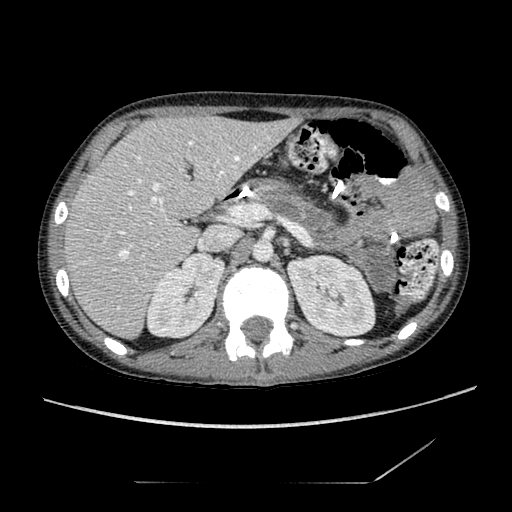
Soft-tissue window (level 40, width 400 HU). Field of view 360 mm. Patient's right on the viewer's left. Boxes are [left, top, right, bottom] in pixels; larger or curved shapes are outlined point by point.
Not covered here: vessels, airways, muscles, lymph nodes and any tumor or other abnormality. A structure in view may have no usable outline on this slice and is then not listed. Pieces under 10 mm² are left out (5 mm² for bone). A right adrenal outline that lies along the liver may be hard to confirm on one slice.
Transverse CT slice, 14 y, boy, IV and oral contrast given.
Outlined structures:
- Spinal canal: [242, 316, 270, 339]
- Liver: outline 200,116 250,122 293,117 302,117 303,120 249,166 219,198 214,199 208,209 179,220 183,227 198,231 197,239 190,251 166,270 155,284 140,333 133,339 125,339 93,321 74,294 65,255 66,227 74,198 82,182 105,154 141,123 157,118
- Spleen: [395, 297, 409, 313]
- Stomach: [240, 178, 289, 201]
- Pancreas: outline 285,194 299,194 321,207 325,211 327,224 347,248 358,253 373,250 386,252 395,267 395,280 392,287 383,292 375,290 366,274 355,263 311,243 305,229 262,203 263,200 275,199
- Duodenum: outline 236,185 238,185 238,196 243,202 239,204 221,204 220,200
- Small intestine: outline 339,118 365,120 384,131 400,147 420,173 435,206 438,219 429,233 381,247 359,249 345,243 336,232 335,225 346,212 332,202 328,177 338,157 339,147 320,130 317,122
- Large intestine: [280, 120, 338, 175]; [389, 236, 439, 298]
- Right kidney: outline 197,253 207,253 214,260 220,259 224,262 210,314 197,329 183,337 152,334 147,327 147,312 159,281 170,269 179,268 188,256
- Left kidney: outline 313,255 339,258 362,274 374,305 374,324 370,330 359,335 338,337 317,329 308,321 288,275 287,264 291,260
- Bones: [55, 202, 67, 223]; [56, 269, 68, 295]; outline 106,338 110,338 120,343 126,349 125,353 117,354 112,351 105,344 104,340; outline 253,267 269,269 285,284 288,299 284,325 292,338 292,343 288,353 279,351 265,357 263,350 270,340 269,334 273,329 273,322 268,317 254,314 246,318 239,328 246,344 255,353 253,357 243,355 232,360 225,342 230,331 230,322 224,311 224,290 236,273 244,268; [345, 339, 362, 345]; [398, 322, 416, 339]; [436, 192, 449, 210]; [440, 250, 453, 275]
- Skin surface: outline 205,91 358,98 389,106 404,114 420,129 455,183 469,234 469,265 459,300 442,327 420,349 399,361 346,377 242,389 224,384 180,385 131,377 96,362 67,336 46,302 38,273 40,224 58,176 91,131 119,108 155,96